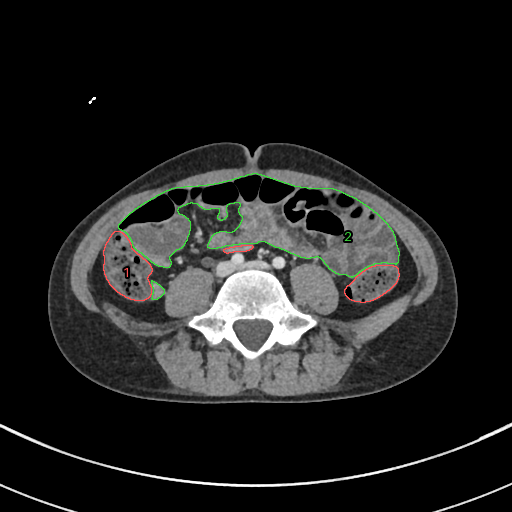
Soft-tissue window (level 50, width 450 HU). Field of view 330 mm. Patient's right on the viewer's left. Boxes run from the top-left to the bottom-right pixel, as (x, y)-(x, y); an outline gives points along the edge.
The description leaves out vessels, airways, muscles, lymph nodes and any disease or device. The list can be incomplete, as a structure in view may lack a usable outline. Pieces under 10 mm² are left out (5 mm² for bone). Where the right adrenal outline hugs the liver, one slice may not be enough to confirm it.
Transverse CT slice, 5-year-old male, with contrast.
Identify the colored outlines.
1: large intestine
2: small intestine
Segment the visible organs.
- Small intestine: outline (252, 173) (295, 186) (333, 188) (356, 198) (376, 212) (393, 231) (399, 251) (398, 262) (375, 263) (351, 277) (335, 273) (317, 256) (300, 257) (264, 241) (207, 247) (214, 233) (231, 232) (239, 225) (242, 217) (238, 212) (238, 202) (227, 205) (227, 216) (222, 220) (217, 218) (218, 208) (204, 209) (191, 202) (179, 207) (178, 212) (190, 221) (190, 230) (184, 245) (169, 257) (169, 267) (151, 262) (118, 228) (118, 224) (135, 208) (166, 190) (213, 184); (151, 280)-(164, 299)
- Large intestine: outline (114, 231) (122, 232) (129, 240) (131, 247) (152, 268) (147, 278) (151, 286) (151, 294) (144, 300) (134, 300) (125, 297) (117, 292) (106, 279) (103, 270) (103, 250); (223, 245)-(253, 253); outline (375, 265) (396, 266) (399, 273) (396, 283) (385, 293) (373, 300) (360, 302) (349, 299) (344, 293) (346, 286) (362, 271)
- Bones: outline (256, 270) (271, 274) (281, 285) (290, 303) (299, 312) (309, 315) (315, 324) (293, 343) (284, 345) (276, 341) (257, 356) (249, 358) (225, 338) (212, 343) (189, 322) (210, 309) (225, 280) (244, 271) with a hole (255, 317) (268, 319) (273, 324) (269, 337) (257, 352) (246, 349) (232, 329) (236, 319)
- Skin surface: outline (219, 142) (249, 148) (281, 142) (315, 150) (356, 171) (430, 226) (451, 261) (457, 310) (447, 343) (424, 369) (387, 389) (342, 399) (301, 403) (185, 403) (145, 399) (114, 391) (86, 377) (65, 357) (50, 326) (48, 287) (52, 266) (67, 237) (94, 209) (145, 172) (178, 154)